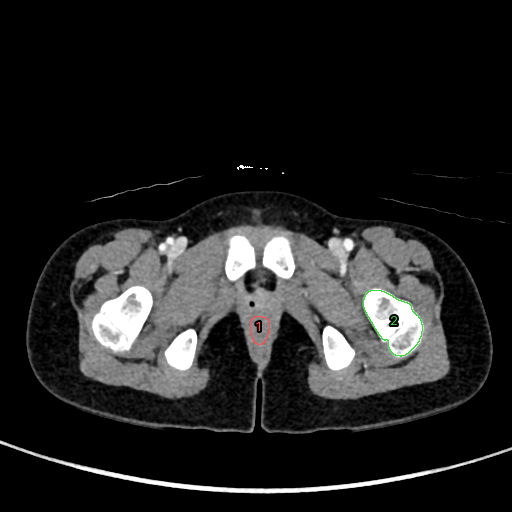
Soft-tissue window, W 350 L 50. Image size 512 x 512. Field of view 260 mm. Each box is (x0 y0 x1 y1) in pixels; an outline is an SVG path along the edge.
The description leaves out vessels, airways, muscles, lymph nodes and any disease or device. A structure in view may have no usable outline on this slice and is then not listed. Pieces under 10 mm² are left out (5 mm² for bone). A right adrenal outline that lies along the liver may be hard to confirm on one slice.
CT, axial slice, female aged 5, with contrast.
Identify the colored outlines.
1: rectum
2: left proximal femur
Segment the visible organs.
| Structure | Location |
|---|---|
| Right proximal femur | outline M134 287H142L149 293L151 298L149 310L138 333L126 349L117 350L107 347L96 337L93 328L94 317L100 312L104 303L117 298Z |
| Rectum | (250 316 269 344) |
| Urinary bladder | (253 268 269 282) |
| Left proximal femur | outline M370 290H381L409 303L412 310L420 318L422 331L419 341L405 355H395L390 351L388 341L381 338L367 316L363 307V299Z |
| Other bones | (165 329 196 369); (225 236 255 280); (263 237 294 278); (322 326 354 370) |
| Skin surface | outline M255 190L294 194L343 216L412 224L448 244L471 274L489 323L491 364L479 390L453 409L407 423L365 431H328L295 436L262 430L241 433L161 430L123 423L71 407L41 384L27 353L28 312L45 264L68 237L99 222L121 218H167L214 196Z |